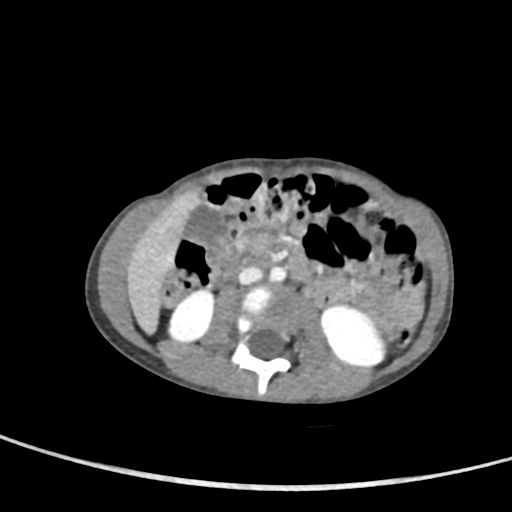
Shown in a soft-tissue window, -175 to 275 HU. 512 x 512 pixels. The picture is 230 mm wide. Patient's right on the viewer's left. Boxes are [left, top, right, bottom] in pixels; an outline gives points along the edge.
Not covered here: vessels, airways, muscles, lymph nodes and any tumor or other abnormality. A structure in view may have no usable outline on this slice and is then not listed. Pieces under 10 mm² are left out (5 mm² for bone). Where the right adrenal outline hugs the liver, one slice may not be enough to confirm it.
Axial CT image, female aged 4, with contrast.
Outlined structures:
- Liver: outline 189,191 195,192 197,199 183,218 179,238 161,282 157,328 154,333 148,335 138,322 130,302 130,256 139,237 152,220 173,200
- Gallbladder: [183, 204, 226, 245]
- Small intestine: [197, 170, 264, 213]; [242, 232, 274, 268]; outline 331,216 341,216 358,229 380,260 393,270 414,267 423,259 427,275 425,308 415,325 399,325 384,335 375,319 361,307 335,301 318,308 304,294 303,283 292,275 288,262 290,253 300,242 290,233 290,225 296,221 307,222
- Large intestine: outline 292,171 329,173 354,182 377,196 415,232 421,248 418,261 397,268 387,264 373,242 341,214 293,219 283,232 270,228 255,233 244,257 221,282 196,287 170,308 163,307 164,279 180,241 186,239 205,247 219,244 227,237 230,219 255,197 264,180 272,174; [387, 329, 412, 352]
- Right kidney: [168, 289, 214, 342]
- Left kidney: outline 338,304 360,310 377,326 385,344 384,358 380,362 370,366 352,365 339,359 332,351 322,329 321,315 327,308
- Bones: outline 241,342 247,348 249,353 255,358 265,362 268,362 276,358 283,358 287,360 290,364 285,371 278,370 270,376 267,381 265,391 262,394 258,391 258,374 253,370 241,368 237,363 235,363 232,360; [238, 318, 250, 331]; [244, 289, 269, 312]
- Skin surface: outline 274,158 323,159 363,170 425,202 446,230 454,276 452,308 446,330 436,347 417,367 382,389 355,399 311,405 233,399 202,393 169,381 126,357 102,335 90,315 85,295 90,257 105,229 125,207 213,164